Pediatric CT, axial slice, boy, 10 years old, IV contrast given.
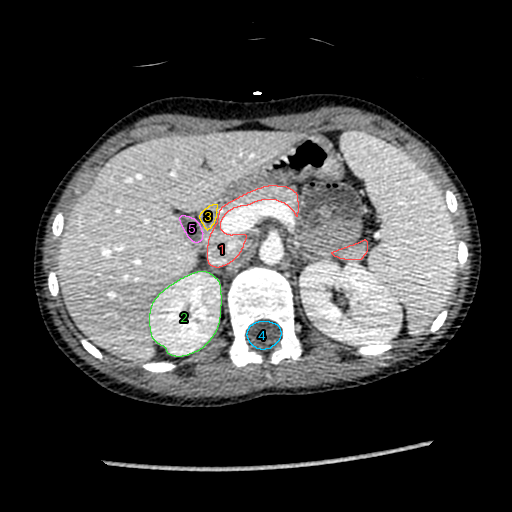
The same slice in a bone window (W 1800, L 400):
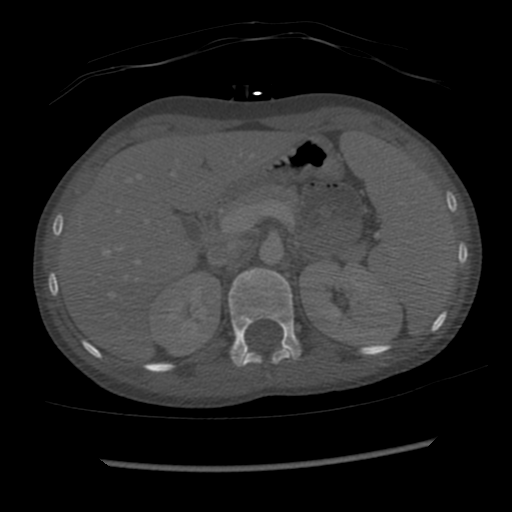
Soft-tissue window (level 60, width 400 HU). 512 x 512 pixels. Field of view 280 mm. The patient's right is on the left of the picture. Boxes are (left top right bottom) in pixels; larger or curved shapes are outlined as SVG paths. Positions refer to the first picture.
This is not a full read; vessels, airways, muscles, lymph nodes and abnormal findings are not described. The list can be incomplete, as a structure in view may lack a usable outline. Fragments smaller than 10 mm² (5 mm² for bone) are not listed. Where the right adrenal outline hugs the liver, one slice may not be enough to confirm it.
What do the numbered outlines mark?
1: pancreas
2: right kidney
3: duodenum
4: vertebral canal
5: gallbladder
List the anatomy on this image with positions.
| Structure | Location |
|---|---|
| Liver | outline M230 131L301 132L303 135L238 177L196 213L175 211L181 229L196 250L197 261L191 269L163 285L149 300L146 324L153 356L147 361L137 362L106 351L75 324L62 294L58 249L70 212L106 162L122 150L157 138Z |
| Right kidney | outline M197 271L209 272L219 281V323L213 336L202 348L187 355H171L151 336L150 308L154 299L165 288Z |
| Gallbladder | (179 215 203 242) |
| Duodenum | (199 204 217 230) |
| Pancreas | outline M268 185L286 186L296 192L298 201L297 216L286 204L275 199H262L247 205L234 207L224 215L220 222V228L225 233L231 235L245 234L246 238L243 247L239 254L229 263L219 267L210 265L207 260L208 239L217 222L221 207L247 192Z; (331 239 367 259) |
| Stomach | outline M312 133L323 135L334 145L343 167L341 176L267 183L257 185L234 197L224 196V190L228 186L261 169Z |
| Vertebral canal | (246 321 281 349) |
| Left kidney | outline M319 260L335 261L342 266L347 262L363 266L400 303L403 316L397 334L388 341L360 347L336 341L319 331L306 314L298 285L303 268Z |
| Small bowel | outline M327 179L349 184L358 194L363 207V230L355 242L343 247L318 246L303 236L300 231L299 205L302 186L309 181Z |
| Spleen | outline M345 130L374 136L406 154L433 181L449 213L457 254L455 286L443 310L418 337L410 335L403 304L368 268V253L378 240L381 224L364 183L352 172L340 152L339 137Z |
| Bone | (48 272 58 295); (52 214 63 236); (82 340 101 358); (144 362 174 372); outline M252 268L273 270L283 276L289 284L294 334L301 350L296 359L290 356L277 363L272 362V355L281 347L283 330L275 320L268 317L255 319L244 333L248 350L260 356L261 361L238 367L231 358L230 350L235 336L228 293L235 278Z; (359 343 390 355); (431 311 446 331); (446 191 457 211); (458 242 467 263) |
| Body surface (skin) | outline M304 94L351 96L380 106L428 140L459 178L475 212L481 261L475 294L455 334L423 363L365 385L321 393L271 395L220 407L146 403L114 393L92 380L52 339L42 318L34 286L38 225L59 182L114 123L155 100L190 96L245 101Z |